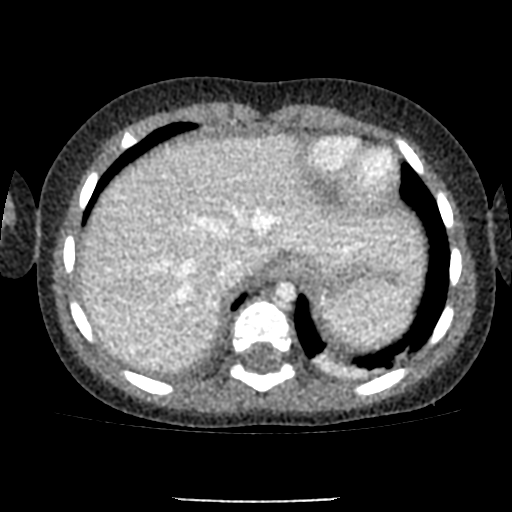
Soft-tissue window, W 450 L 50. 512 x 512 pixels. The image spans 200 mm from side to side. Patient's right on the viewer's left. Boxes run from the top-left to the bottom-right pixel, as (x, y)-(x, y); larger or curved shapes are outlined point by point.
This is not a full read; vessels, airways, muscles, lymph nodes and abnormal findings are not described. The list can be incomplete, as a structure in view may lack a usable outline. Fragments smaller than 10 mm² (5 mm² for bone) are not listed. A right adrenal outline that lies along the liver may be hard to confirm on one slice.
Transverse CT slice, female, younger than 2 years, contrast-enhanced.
On this slice:
Spinal canal at outline (261, 342) (273, 346) (277, 351) (277, 362) (273, 368) (267, 372) (256, 372) (251, 369) (248, 363) (249, 351) (253, 346). Right lung at outline (178, 122) (189, 123) (194, 126) (155, 144) (133, 160) (128, 162) (109, 180) (98, 193) (91, 205) (93, 195) (100, 179) (124, 152) (137, 144) (153, 131) (169, 124). Left lung at outline (406, 337) (407, 344) (401, 350) (392, 353) (387, 359) (381, 363) (376, 362) (376, 359) (378, 357) (388, 354) (399, 342) (401, 342); outline (404, 165) (415, 173) (435, 202) (445, 231) (449, 254) (447, 290) (443, 306) (431, 332) (417, 348) (412, 347) (408, 334) (414, 326) (426, 296) (432, 260) (432, 244) (422, 216) (401, 192). Heart: outline (325, 133) (363, 138) (394, 150) (399, 162) (399, 192) (393, 204) (382, 211) (362, 213) (334, 202) (321, 190) (308, 172) (304, 148) (310, 138). Esophagus: outline (287, 256) (296, 256) (311, 264) (313, 267) (313, 274) (311, 279) (307, 283) (303, 283) (287, 277) (280, 272) (277, 264) (282, 258). Liver at outline (270, 133) (288, 134) (301, 140) (303, 163) (310, 179) (337, 206) (362, 215) (376, 215) (401, 207) (415, 216) (424, 248) (421, 284) (415, 305) (411, 305) (399, 284) (385, 273) (327, 271) (301, 255) (279, 252) (263, 261) (226, 293) (219, 307) (211, 347) (193, 367) (176, 375) (158, 375) (116, 361) (106, 350) (92, 323) (80, 277) (84, 234) (103, 193) (126, 169) (160, 150) (197, 140). Spleen: outline (366, 276) (377, 276) (397, 286) (411, 311) (407, 324) (399, 334) (386, 344) (369, 350) (345, 342) (324, 317) (325, 307) (338, 293). The stomach is at (319, 272)-(360, 295). The skeleton is at (63, 236)-(74, 272); (70, 302)-(92, 341); (79, 172)-(97, 208); (121, 132)-(136, 147); (124, 371)-(172, 395); outline (238, 364) (245, 371) (256, 373) (259, 375) (278, 372) (284, 364) (288, 364) (291, 366) (294, 374) (290, 378) (285, 379) (269, 389) (260, 391) (248, 385) (240, 379) (235, 378) (231, 374) (232, 368); outline (258, 301) (273, 304) (285, 316) (288, 325) (286, 336) (290, 339) (289, 347) (285, 351) (274, 347) (269, 341) (255, 341) (244, 350) (236, 351) (233, 345) (235, 323) (240, 314) (248, 306); (356, 369)-(405, 395); (396, 140)-(423, 173); (431, 307)-(453, 343); (437, 192)-(453, 227); (450, 248)-(461, 284). The outer skin contour is at outline (198, 76) (254, 81) (340, 78) (395, 92) (419, 105) (451, 133) (484, 184) (510, 208) (507, 212) (511, 240) (510, 278) (497, 292) (489, 329) (479, 353) (462, 378) (445, 395) (414, 411) (347, 423) (201, 431) (142, 419) (114, 409) (87, 391) (69, 372) (50, 339) (33, 286) (25, 279) (1, 275) (0, 239) (4, 211) (1, 203) (16, 187) (39, 180) (72, 135) (110, 101) (155, 82).